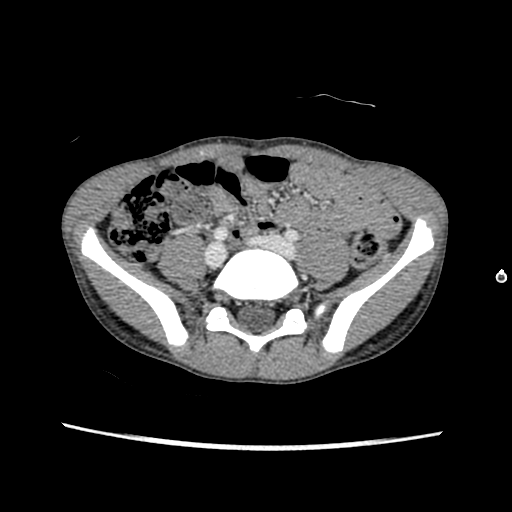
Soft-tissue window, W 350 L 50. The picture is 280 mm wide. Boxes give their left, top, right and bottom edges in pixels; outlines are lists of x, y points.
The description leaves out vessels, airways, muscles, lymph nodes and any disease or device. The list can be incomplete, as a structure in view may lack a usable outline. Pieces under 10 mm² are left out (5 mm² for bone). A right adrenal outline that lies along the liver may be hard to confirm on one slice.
Transverse CT slice, 7 y, boy, with intravenous contrast.
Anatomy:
Small intestine at outline (234, 154) (278, 156) (337, 170) (367, 182) (383, 192) (394, 205) (401, 217) (399, 230) (387, 238) (367, 228) (317, 233) (282, 228) (254, 235) (239, 247) (231, 248) (228, 245) (230, 228) (225, 223) (203, 220) (180, 225) (165, 209) (116, 205) (131, 187) (156, 171) (199, 159). The large intestine is at outline (122, 207) (159, 209) (169, 212) (173, 224) (172, 234) (156, 260) (148, 263) (131, 261) (108, 243) (106, 238) (108, 221); left=350, top=231, right=386, bottom=268. Bones: outline (90, 228) (94, 231) (103, 250) (116, 264) (130, 275) (159, 290) (170, 299) (187, 333) (187, 337) (181, 345) (168, 342) (157, 314) (135, 290) (82, 253) (82, 241); outline (215, 307) (221, 307) (226, 311) (226, 317) (232, 327) (252, 336) (264, 336) (279, 329) (283, 324) (286, 313) (291, 309) (298, 309) (301, 311) (306, 326) (301, 333) (277, 336) (265, 342) (257, 351) (254, 351) (250, 349) (249, 344) (244, 339) (231, 332) (225, 330) (212, 331) (207, 328) (206, 326) (208, 322) (206, 321) (206, 318) (211, 310); outline (254, 249) (267, 250) (281, 256) (290, 266) (297, 284) (286, 294) (275, 299) (241, 299) (214, 286) (216, 279) (228, 262) (243, 255) (247, 250); outline (418, 219) (424, 221) (426, 227) (430, 230) (433, 246) (407, 263) (376, 290) (360, 306) (350, 322) (341, 350) (336, 352) (328, 351) (324, 347) (323, 340) (328, 332) (333, 315) (341, 302) (350, 294) (379, 279) (396, 264) (408, 247). The skin surface is at outline (215, 136) (315, 140) (359, 158) (407, 168) (438, 192) (448, 218) (441, 273) (427, 309) (399, 343) (373, 359) (315, 379) (273, 385) (201, 377) (135, 351) (104, 328) (80, 292) (64, 246) (61, 224) (68, 199) (81, 183) (106, 168).